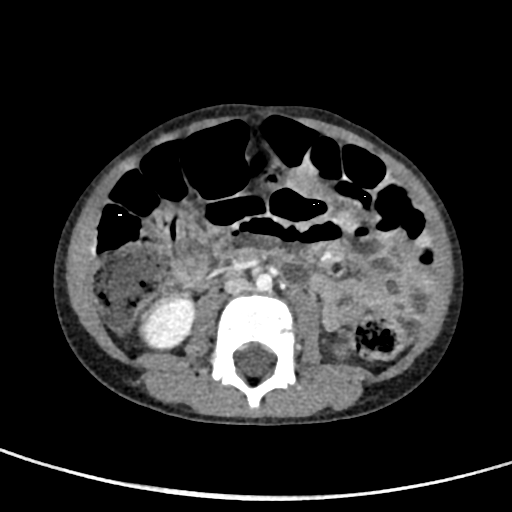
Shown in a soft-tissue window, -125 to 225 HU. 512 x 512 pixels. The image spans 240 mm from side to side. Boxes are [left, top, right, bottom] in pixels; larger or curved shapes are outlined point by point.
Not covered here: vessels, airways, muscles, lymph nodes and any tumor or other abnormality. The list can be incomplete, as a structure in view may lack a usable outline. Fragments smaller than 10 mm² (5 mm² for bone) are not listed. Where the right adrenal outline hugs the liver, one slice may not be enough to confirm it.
Transverse CT slice, 4 y, male, with contrast.
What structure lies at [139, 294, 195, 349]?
Right kidney.
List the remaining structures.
Large bowel: outline 272,113 289,116 318,130 319,135 304,161 270,188 260,186 256,178 230,197 195,201 198,222 195,238 182,244 159,241 184,266 200,273 198,285 192,291 169,293 154,300 140,312 129,330 122,333 113,331 94,302 90,270 93,227 102,207 109,201 107,193 114,182 160,142 234,117 249,120 258,127 262,119; [348, 314, 403, 360]
Small bowel: outline 323,135 359,144 380,156 390,174 409,190 425,215 437,253 437,297 420,333 407,345 395,321 389,315 370,308 337,329 327,329 322,323 323,303 319,297 306,286 288,285 269,258 247,255 220,260 212,257 207,269 202,271 186,265 176,255 175,249 179,246 209,242 201,218 203,203 227,200 247,192 267,194 281,186 293,170 304,164 313,145
Left kidney: [333, 342, 350, 358]
Bone: outline 253,295 273,298 286,306 291,317 289,330 293,336 292,365 295,379 284,388 275,387 267,391 254,407 249,404 243,391 234,385 222,383 221,378 216,380 212,375 218,329 224,310 232,300 with a hole 247,341 262,343 278,356 274,373 254,387 246,384 236,374 232,358 233,351
Body surface (skin): outline 230,104 273,109 310,107 341,116 410,159 445,205 459,239 463,260 464,288 459,318 449,345 435,368 397,401 359,417 311,425 201,423 167,415 122,397 97,380 71,349 56,311 53,269 60,233 74,203 105,165 149,131 188,112